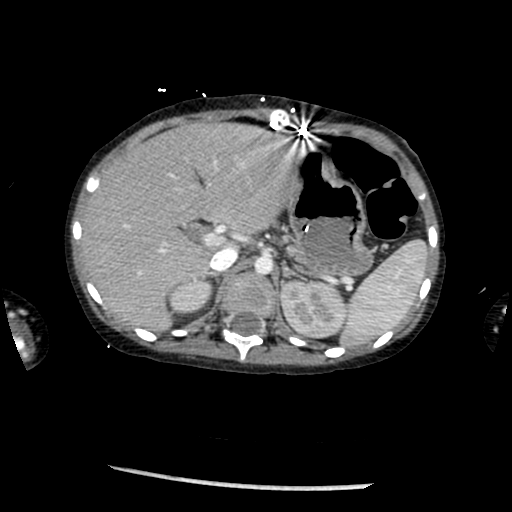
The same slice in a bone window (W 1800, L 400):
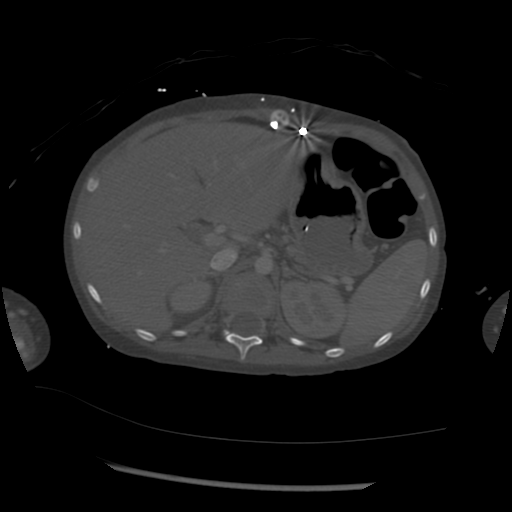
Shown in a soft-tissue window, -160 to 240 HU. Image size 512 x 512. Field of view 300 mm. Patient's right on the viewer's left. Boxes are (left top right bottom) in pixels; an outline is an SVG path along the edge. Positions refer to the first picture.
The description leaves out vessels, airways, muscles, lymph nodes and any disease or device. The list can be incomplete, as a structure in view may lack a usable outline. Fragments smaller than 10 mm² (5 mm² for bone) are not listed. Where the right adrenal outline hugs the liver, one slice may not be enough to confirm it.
Axial CT, female, 6 years old, IV and oral contrast given.
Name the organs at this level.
Spinal canal, liver, gallbladder, spleen, stomach, large intestine, right kidney and left kidney.
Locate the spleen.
Outline M414 239L424 240L428 253L421 283L405 314L390 329L369 341L352 347L340 345V333L347 319V304L354 292L388 257Z.
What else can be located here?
Spinal canal: outline M241 311H252L256 313L259 317L261 323L258 330L255 333L250 335H241L234 329L232 325V319L236 313Z
Liver: outline M204 122L248 124L301 140L304 143L302 153L293 171L296 193L268 227L255 235L244 234L224 223L204 218L182 222L178 230L184 237L199 245L221 247L209 257L205 274L184 281L166 293L165 304L171 317L167 328L158 331L128 326L113 316L99 290L82 269L79 251L83 207L96 191L103 173L124 154L162 132Z
Gallbladder: outline M189 223L210 224L212 226V229L203 235L202 242H198L182 233L180 230L183 225Z
Stomach: outline M311 148L317 149L331 162L339 180L352 185L359 193L365 221L361 241L372 257L371 267L362 273L313 271L288 254L289 246L298 238L290 220V211L300 190L296 169L302 156Z
Large intestine: outline M336 135L363 140L399 164L403 176L419 201V209L399 240L384 242L369 233L361 190L349 177L337 170L330 157V142Z
Right kidney: outline M193 280L204 281L211 284L209 298L200 308L194 311H175L170 304V294L176 287Z
Left kidney: outline M291 280L318 281L332 286L338 291L345 306V319L335 333L324 337H309L297 332L290 325L282 308L280 294L282 286Z
Bones: (17 340 23 348); (73 222 81 239); (87 178 97 191); (87 283 101 303); (136 330 155 341); (173 330 186 335); outline M224 330L236 333L243 337L256 335L261 338L262 342L260 344L250 346L242 359L239 349L233 343H230L226 340Z; (290 337 304 345); (325 347 344 357); (374 331 392 347); (420 279 430 298); (428 227 437 246)
Skin surface: outline M10 295L19 296L29 302L41 315L47 328V335L49 338L47 350L42 359L36 363H28L23 359L14 340L8 314L6 312V300Z; outline M232 94L281 96L365 118L402 138L419 159L441 210L445 232V271L439 298L429 320L394 355L361 367L314 375L236 373L130 355L108 343L88 320L72 286L64 256L68 206L84 167L107 142L155 110L200 96L225 97Z; outline M502 295H505L507 297L502 323L496 341L492 345H490L485 341L483 334L484 317L489 308Z